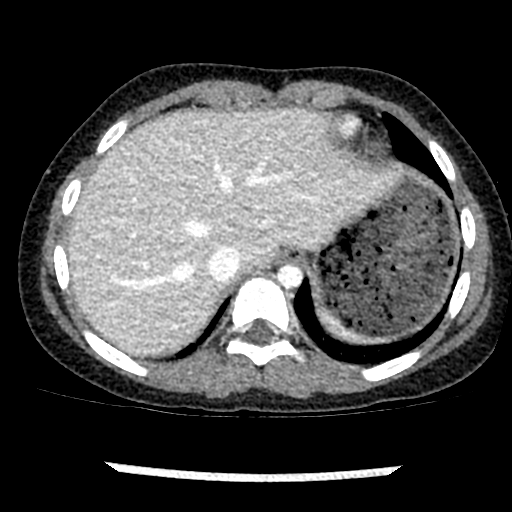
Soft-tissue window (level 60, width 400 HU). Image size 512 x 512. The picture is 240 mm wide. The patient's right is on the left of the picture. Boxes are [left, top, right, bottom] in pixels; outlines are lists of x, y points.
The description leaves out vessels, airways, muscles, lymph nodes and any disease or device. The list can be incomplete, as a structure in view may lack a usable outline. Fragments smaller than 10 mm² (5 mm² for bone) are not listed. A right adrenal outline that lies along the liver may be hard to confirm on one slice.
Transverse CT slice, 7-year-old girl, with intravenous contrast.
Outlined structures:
- Vertebral canal: [249, 325, 271, 344]
- Right lung: [208, 307, 222, 330]
- Left lung: outline 303,284 307,285 309,291 311,311 313,313 314,318 312,321 308,321 307,325 302,321 296,312 296,308 294,305 296,295; outline 386,115 393,117 401,123 431,155 433,161 437,165 446,182 446,188 444,188 434,177 397,155 390,130 384,120
- Heart: outline 340,109 368,113 382,123 390,149 395,157 395,163 389,170 380,174 373,173 343,163 331,155 326,145 327,130 332,114
- Esophagus: outline 288,247 299,248 303,250 306,253 308,259 307,263 302,266 294,262 288,261 277,266 274,262 276,256 280,251
- Liver: outline 260,107 303,107 327,112 325,148 340,164 375,176 382,176 400,164 405,163 408,167 391,183 326,229 312,249 285,245 267,263 240,274 222,295 204,328 183,348 166,356 138,356 122,349 90,323 75,292 70,236 84,189 111,149 129,133 155,118 182,109
- Spleen: outline 317,308 323,309 331,320 340,329 354,336 365,339 378,340 382,341 382,343 350,344 337,339 327,332 322,326 316,313
- Stomach: outline 407,170 420,172 431,180 453,209 459,238 453,281 440,309 416,331 389,339 359,336 337,324 320,304 313,275 314,251 321,237 336,223 390,186
- Bone: outline 57,247 62,248 67,260 69,278 67,284 64,287 62,287 58,282 54,266 54,251; [62, 180, 79, 213]; outline 88,332 94,334 112,347 125,354 142,367 145,370 145,373 139,375 127,371 102,357 92,348 86,339 85,335; [98, 121, 125, 151]; outline 234,340 238,340 259,347 267,346 274,342 285,340 293,347 296,354 281,354 270,359 265,363 257,364 244,354 231,353 228,351 228,345; outline 257,279 271,281 282,292 288,314 287,329 283,330 270,321 260,317 252,320 243,328 236,328 234,326 232,313 236,297 245,284; outline 413,352 418,354 416,360 405,369 393,375 378,380 369,380 364,376 365,370; [430, 143, 454, 179]; outline 464,273 467,273 469,276 469,288 461,307 453,315 450,312 450,301 456,284; [461, 209, 475, 246]
- Body surface (skin): outline 199,62 260,68 351,66 378,70 413,85 442,111 479,158 510,215 510,301 493,347 476,370 436,393 359,409 318,414 220,413 158,407 117,397 74,374 42,347 22,307 18,255 26,213 44,172 69,137 123,84 157,67